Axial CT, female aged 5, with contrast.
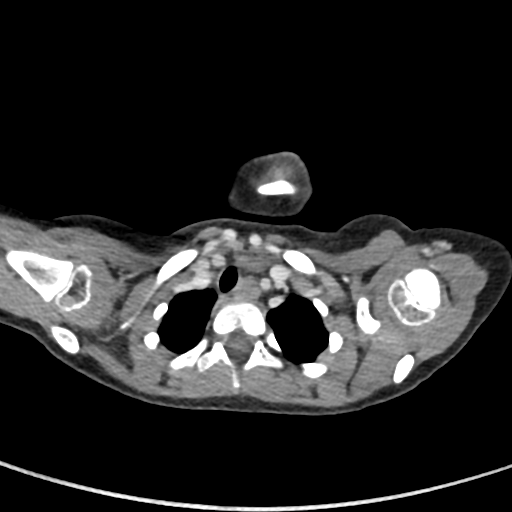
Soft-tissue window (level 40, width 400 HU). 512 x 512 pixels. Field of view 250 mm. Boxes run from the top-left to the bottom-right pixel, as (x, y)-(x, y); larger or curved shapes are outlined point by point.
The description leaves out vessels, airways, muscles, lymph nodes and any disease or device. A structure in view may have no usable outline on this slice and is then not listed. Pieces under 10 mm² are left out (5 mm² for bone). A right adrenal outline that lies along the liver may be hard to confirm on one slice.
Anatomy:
| Organ or tissue | Where |
|---|---|
| Right lung | (159, 290)-(215, 351) |
| Spinal canal | (225, 329)-(252, 361) |
| Esophagus | (236, 276)-(258, 299) |
| Left lung | outline (292, 296) (304, 298) (311, 303) (327, 333) (326, 345) (311, 361) (296, 362) (288, 358) (268, 321) (269, 312) |
| Bones | outline (12, 251) (32, 252) (56, 260) (71, 261) (75, 267) (80, 264) (86, 265) (92, 273) (88, 301) (73, 311) (60, 310) (53, 299) (44, 299) (12, 267) (7, 259) (8, 254); (52, 327)-(77, 352); (144, 332)-(158, 348); (154, 304)-(166, 318); outline (186, 250) (193, 250) (195, 252) (195, 256) (193, 259) (166, 279) (158, 281) (158, 275) (165, 263) (176, 254); outline (201, 342) (205, 343) (203, 350) (204, 354) (209, 352) (216, 343) (220, 343) (225, 351) (228, 361) (226, 362) (218, 360) (205, 368) (200, 368) (196, 364) (187, 365) (179, 368) (174, 368) (172, 366) (172, 362) (176, 358) (190, 351); (214, 304)-(264, 335); outline (257, 342) (260, 342) (268, 353) (279, 362) (278, 365) (256, 365) (250, 368) (246, 367) (246, 364); (259, 181)-(292, 193); (268, 335)-(277, 347); (284, 250)-(314, 273); (304, 364)-(325, 377); (314, 299)-(327, 314); (330, 332)-(341, 351); outline (363, 298) (367, 301) (369, 314) (379, 324) (377, 329) (372, 333) (364, 331) (357, 320) (358, 302) (360, 299); (387, 270)-(439, 329); (394, 355)-(413, 381) |
| Skin surface | outline (272, 152) (293, 154) (304, 164) (309, 176) (309, 193) (301, 219) (313, 228) (331, 229) (361, 216) (379, 214) (415, 227) (450, 227) (476, 232) (510, 248) (510, 289) (466, 344) (414, 388) (364, 409) (333, 415) (167, 407) (110, 389) (72, 369) (25, 333) (1, 325) (1, 204) (40, 217) (90, 214) (149, 232) (169, 232) (223, 214) (229, 207) (232, 181) (240, 166) (251, 158) |